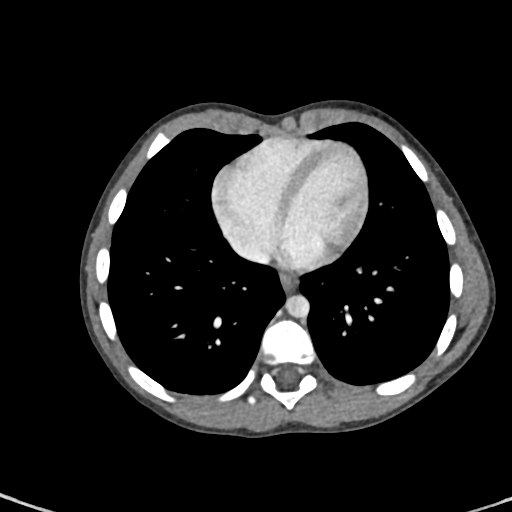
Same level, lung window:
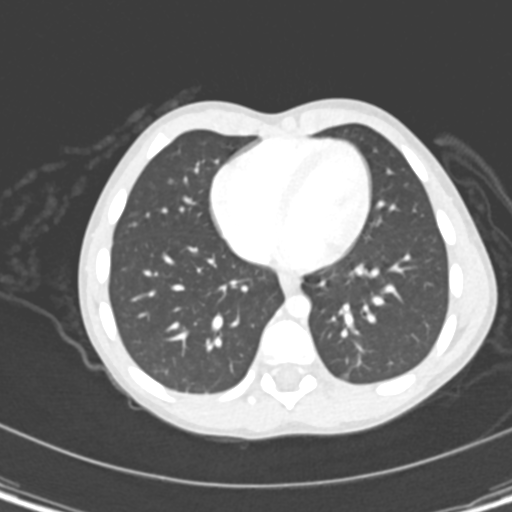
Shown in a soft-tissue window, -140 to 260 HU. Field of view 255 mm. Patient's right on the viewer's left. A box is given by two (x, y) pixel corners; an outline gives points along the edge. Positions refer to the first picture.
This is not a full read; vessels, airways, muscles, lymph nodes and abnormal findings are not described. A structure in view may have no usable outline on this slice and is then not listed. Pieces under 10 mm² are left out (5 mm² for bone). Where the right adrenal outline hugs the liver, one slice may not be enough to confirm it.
Pediatric CT, axial slice, boy aged 5, with contrast.
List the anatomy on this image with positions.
Spinal canal: (275, 367)-(298, 389). Right lung at outline (197, 128) (229, 136) (255, 134) (259, 137) (255, 144) (219, 168) (211, 182) (209, 202) (215, 223) (230, 248) (244, 260) (274, 270) (285, 296) (263, 329) (257, 352) (245, 376) (236, 385) (217, 393) (169, 389) (143, 371) (122, 343) (108, 297) (112, 234) (132, 186) (144, 167) (165, 146) (179, 134) with a hole (217, 315) (222, 318) (222, 325) (215, 330) (211, 322). Left lung at outline (351, 122) (372, 128) (403, 155) (429, 197) (447, 251) (449, 302) (445, 320) (431, 350) (412, 369) (374, 383) (349, 383) (335, 377) (326, 368) (308, 326) (310, 300) (300, 288) (305, 274) (329, 266) (345, 254) (360, 233) (370, 209) (370, 177) (358, 150) (343, 139) (315, 136) (325, 128) with a hole (345, 303) (354, 319) (350, 328) (339, 312). Heart at outline (275, 138) (342, 143) (356, 153) (363, 166) (367, 183) (363, 221) (349, 244) (329, 263) (304, 271) (292, 271) (249, 259) (233, 248) (218, 222) (212, 202) (212, 187) (219, 172) (260, 143). The esophagus is at (281, 276)-(298, 293). Bones at (96, 249)-(109, 282); (99, 302)-(115, 339); (108, 190)-(125, 223); outline (130, 367) (136, 368) (159, 384) (163, 388) (165, 393) (173, 400) (168, 401) (162, 399) (144, 389) (131, 376) (129, 372); (147, 133)-(168, 157); outline (250, 371) (253, 371) (253, 379) (242, 393) (229, 400) (220, 399) (223, 395) (239, 385) (246, 378); outline (264, 374) (268, 374) (271, 377) (275, 385) (275, 389) (280, 393) (297, 391) (300, 388) (300, 382) (308, 375) (315, 379) (316, 385) (314, 388) (299, 398) (289, 409) (282, 402) (262, 387) (261, 380); (263, 321)-(313, 363); outline (407, 375) (412, 375) (414, 377) (414, 380) (403, 391) (389, 395) (382, 395) (378, 393) (377, 389) (380, 385); (402, 146)-(427, 180); (437, 211)-(455, 244); outline (452, 315) (455, 317) (456, 321) (454, 332) (446, 348) (440, 354) (438, 354) (438, 340) (447, 320); (450, 264)-(462, 296). The skin surface is at outline (327, 100) (358, 102) (383, 112) (407, 130) (442, 169) (465, 207) (491, 267) (495, 303) (487, 331) (474, 353) (450, 378) (406, 410) (369, 427) (335, 433) (239, 437) (203, 433) (176, 425) (140, 403) (116, 380) (88, 333) (80, 300) (80, 261) (96, 206) (114, 172) (137, 140) (153, 124) (176, 110) (195, 104) (224, 103) (274, 114).